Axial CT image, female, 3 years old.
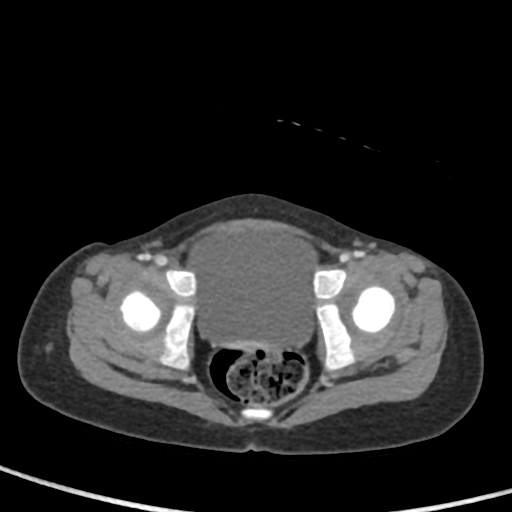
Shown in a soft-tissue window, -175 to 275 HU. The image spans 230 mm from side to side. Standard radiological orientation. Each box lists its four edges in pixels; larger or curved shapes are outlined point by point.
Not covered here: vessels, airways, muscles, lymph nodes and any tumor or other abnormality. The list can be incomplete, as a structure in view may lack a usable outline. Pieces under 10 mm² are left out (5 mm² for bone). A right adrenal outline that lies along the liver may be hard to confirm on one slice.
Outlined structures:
- Right femoral head: left=121, top=292, right=159, bottom=330
- Urinary bladder: outline (244, 227) (291, 234) (309, 243) (316, 252) (316, 264) (311, 275) (313, 329) (301, 345) (285, 347) (252, 339) (213, 343) (205, 340) (199, 332) (198, 280) (189, 254) (204, 236)
- Rectum: outline (224, 346) (274, 347) (302, 352) (309, 367) (307, 383) (295, 397) (277, 405) (248, 406) (230, 401) (212, 387) (205, 370) (210, 352)
- Left femoral head: left=352, top=286, right=394, bottom=332
- Other bones: left=163, top=306, right=192, bottom=367; left=167, top=271, right=194, bottom=295; left=246, top=410, right=267, bottom=417; left=314, top=270, right=345, bottom=297; left=318, top=304, right=352, bottom=368
- Skin surface: outline (248, 193) (274, 196) (305, 206) (352, 228) (409, 248) (434, 262) (457, 281) (469, 299) (479, 325) (483, 374) (473, 404) (453, 426) (424, 441) (375, 451) (325, 455) (234, 453) (158, 443) (101, 429) (60, 414) (29, 393) (18, 369) (20, 334) (38, 290) (63, 260) (85, 246) (129, 238) (198, 206)